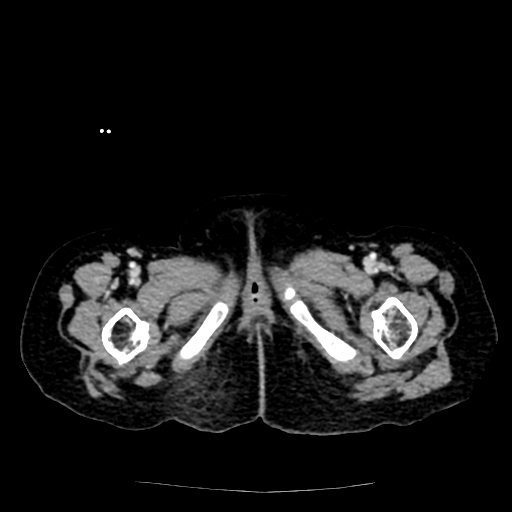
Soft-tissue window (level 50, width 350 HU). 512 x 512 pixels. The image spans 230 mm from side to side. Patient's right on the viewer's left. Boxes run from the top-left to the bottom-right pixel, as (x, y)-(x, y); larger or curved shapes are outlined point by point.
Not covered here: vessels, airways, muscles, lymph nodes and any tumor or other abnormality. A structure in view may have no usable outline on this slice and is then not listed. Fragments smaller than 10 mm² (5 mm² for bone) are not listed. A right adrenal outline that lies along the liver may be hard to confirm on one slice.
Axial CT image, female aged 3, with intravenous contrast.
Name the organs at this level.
Right proximal femur, rectum and left proximal femur.
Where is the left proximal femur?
At (370, 296)-(418, 360).
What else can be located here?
- Right proximal femur: (101, 306)-(149, 364)
- Rectum: (246, 278)-(264, 307)
- Other bones: outline (219, 302) (225, 304) (227, 307) (227, 312) (221, 322) (197, 353) (189, 358) (182, 357) (180, 354) (182, 348) (196, 333) (213, 307); outline (297, 301) (303, 303) (312, 319) (320, 327) (333, 334) (352, 348) (355, 351) (354, 356) (347, 360) (338, 360) (331, 356) (316, 336) (292, 313) (290, 308)
- Outer skin contour: outline (253, 193) (289, 196) (353, 231) (412, 226) (441, 234) (457, 244) (479, 275) (495, 323) (491, 352) (469, 393) (451, 407) (413, 423) (354, 433) (310, 435) (259, 423) (222, 431) (204, 431) (177, 423) (125, 429) (80, 415) (41, 390) (24, 361) (21, 328) (38, 273) (57, 249) (74, 238) (108, 228) (126, 229) (148, 241) (163, 243) (175, 235) (192, 211) (206, 202) (223, 196)